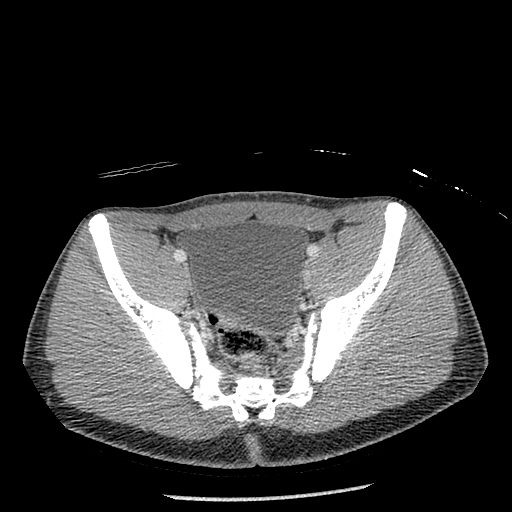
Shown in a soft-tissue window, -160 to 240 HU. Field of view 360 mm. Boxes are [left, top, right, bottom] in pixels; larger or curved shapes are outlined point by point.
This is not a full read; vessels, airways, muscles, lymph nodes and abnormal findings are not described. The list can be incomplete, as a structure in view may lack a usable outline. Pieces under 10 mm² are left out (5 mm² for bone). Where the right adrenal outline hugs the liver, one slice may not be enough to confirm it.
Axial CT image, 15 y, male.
On this slice:
Large intestine: outline 209,312 266,336 274,346 273,354 255,367 246,366 226,358 221,353 216,336 208,322; 10.3 cm²
Urinary bladder: outline 249,221 289,224 307,233 295,314 288,329 279,335 241,325 206,308 196,294 188,257 176,240 183,231; 54.9 cm²
Bones: outline 392,202 405,209 405,218 387,284 362,316 357,331 340,352 340,358 330,372 323,379 314,380 312,368 306,370 311,397 303,405 291,402 278,404 270,419 260,417 266,407 264,404 244,405 247,417 241,421 233,416 227,405 205,409 192,394 200,383 198,377 194,376 188,387 182,387 174,380 149,347 138,325 111,292 89,228 89,222 95,215 105,217 125,278 143,300 169,310 177,318 189,345 193,365 196,360 189,329 193,326 199,334 204,334 201,342 208,362 219,372 217,384 224,395 233,394 242,378 270,380 274,392 281,395 291,388 294,375 303,364 310,324 318,328 322,320 320,312 327,301 357,287 371,271 384,237 384,213 with a hole 318,328 318,340 314,349 311,335
Skin surface: outline 259,190 351,199 390,196 409,204 453,262 479,322 487,359 470,393 414,427 369,447 316,463 269,469 223,470 158,461 99,443 67,427 32,379 24,362 24,345 42,289 80,222 91,212 112,206 163,206 208,194